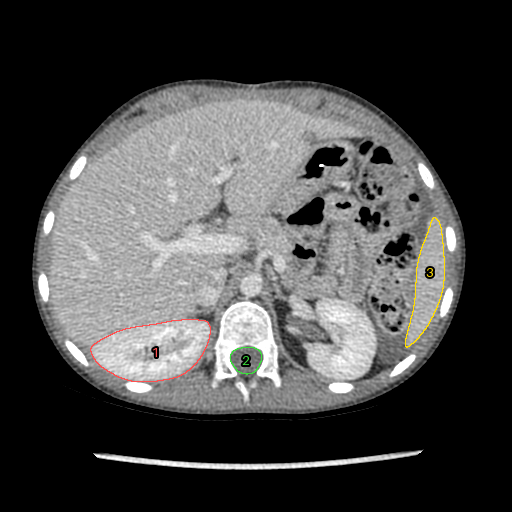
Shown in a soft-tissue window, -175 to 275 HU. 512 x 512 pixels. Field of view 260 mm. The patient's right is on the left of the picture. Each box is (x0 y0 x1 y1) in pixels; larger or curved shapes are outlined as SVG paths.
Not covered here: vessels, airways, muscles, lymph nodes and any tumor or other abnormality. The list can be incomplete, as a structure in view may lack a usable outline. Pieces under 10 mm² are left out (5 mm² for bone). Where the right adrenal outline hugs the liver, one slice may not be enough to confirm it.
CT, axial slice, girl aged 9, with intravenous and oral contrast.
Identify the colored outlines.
1: right kidney
2: spinal canal
3: spleen
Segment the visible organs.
[{"structure": "spinal canal", "location": ["(230 347 261 374)"]},
{"structure": "liver", "location": ["outline M223 100L278 102L346 124L359 130L360 134L328 137L307 147L273 196L269 208L251 222L246 242L225 258L221 271L189 315L130 323L100 335L88 346L80 345L63 328L51 297L53 234L64 198L96 159L136 131L171 114Z"], "area": "105.7 cm²"},
{"structure": "spleen", "location": ["outline M433 217L439 221L442 234L444 256L443 288L428 325L419 337L406 347L405 338L415 297L418 257Z"], "area": "7.2 cm²"},
{"structure": "stomach", "location": ["outline M346 139L352 143L354 149L352 163L346 171L328 181L285 213L281 214L273 210V201L296 171L311 146Z"], "area": "7.4 cm²"},
{"structure": "pancreas", "location": ["(253 216 289 261)"], "area": "2.7 cm²"},
{"structure": "small intestine", "location": ["outline M334 189L350 193L360 203L377 210L399 227L375 251L365 293L359 302L331 295L314 300L298 297L288 292L281 276L292 261L291 240L282 216L308 198Z"], "area": "23.3 cm²"},
{"structure": "large intestine", "location": ["outline M364 138L384 143L399 156L413 173L421 197L420 215L413 227L418 250L409 318L405 331L393 337L386 335L377 325L368 306L367 294L378 250L391 235L405 228L361 201L353 191L352 182L360 164L356 144Z"], "area": "21.3 cm²"},
{"structure": "right kidney", "location": ["outline M181 319L207 321L210 334L197 362L177 377L157 381L127 380L101 367L91 354L90 348L94 343L116 331Z"], "area": "14.5 cm²"},
{"structure": "left kidney", "location": ["outline M319 298H331L355 304L371 321L376 335V348L370 367L363 375L350 380L334 379L317 373L310 366L303 345L305 343L330 345L334 343L315 316V303Z"], "area": "11.1 cm²"},
{"structure": "bones", "location": ["(38 274 49 301)", "(43 212 54 233)", "(65 340 88 365)", "(70 156 86 179)", "(126 382 151 392)", "outline M244 301L256 304L269 317L273 341L277 347L276 372L280 382L278 386L271 378L257 374L263 360V353L250 344L240 345L230 352L229 361L236 372L234 376L221 379L215 377L217 371L215 346L221 324L228 308Z", "(236 382 247 399)", "(329 382 352 393)", "(390 354 415 376)", "(418 163 433 188)", "(440 288 452 316)", "(445 227 455 251)"]},
{"structure": "skin surface", "location": ["outline M182 80L247 83L304 80L337 86L360 96L387 114L422 150L457 210L464 236L465 264L459 299L447 330L430 357L403 383L369 401L317 413L188 414L135 405L107 395L78 375L58 352L40 317L32 282L34 240L46 197L73 154L113 111L146 90Z"]}]